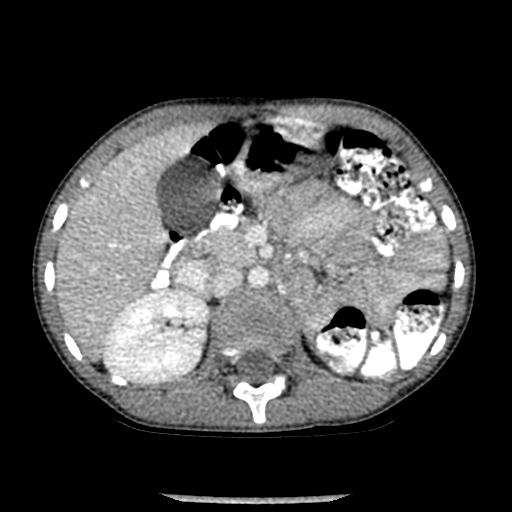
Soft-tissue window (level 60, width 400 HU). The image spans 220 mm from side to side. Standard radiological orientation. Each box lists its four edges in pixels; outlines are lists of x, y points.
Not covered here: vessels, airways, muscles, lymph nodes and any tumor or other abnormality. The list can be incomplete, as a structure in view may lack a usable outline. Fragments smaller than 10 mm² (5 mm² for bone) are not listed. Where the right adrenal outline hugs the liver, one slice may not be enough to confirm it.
Pediatric CT, axial slice, 5-year-old male, with intravenous and oral contrast.
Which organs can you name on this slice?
Spinal canal, liver, gallbladder, stomach, pancreas, duodenum, small intestine, large intestine and right kidney.
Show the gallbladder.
Outline (182, 158) (198, 158) (205, 161) (215, 170) (219, 182) (219, 194) (213, 211) (201, 225) (186, 233) (167, 222) (157, 193) (158, 181) (162, 173); 6.7 cm².
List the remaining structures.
Spinal canal: outline (252, 348) (260, 348) (266, 350) (273, 359) (273, 366) (268, 376) (258, 381) (249, 381) (243, 378) (237, 366) (237, 361) (239, 357) (246, 350)
Liver: outline (201, 120) (215, 122) (159, 173) (155, 183) (155, 200) (164, 230) (163, 247) (155, 270) (147, 287) (113, 315) (102, 341) (101, 356) (93, 362) (70, 334) (57, 300) (56, 257) (68, 217) (90, 184) (122, 151) (162, 129); 30.9 cm²
Stomach: outline (280, 117) (324, 125) (319, 140) (320, 171) (266, 191) (250, 193) (239, 184) (235, 176) (248, 141) (248, 121); 9.5 cm²
Pancreas: outline (230, 231) (239, 232) (253, 246) (255, 250) (255, 258) (250, 265) (246, 267) (234, 267) (230, 264) (216, 260) (206, 251) (205, 243) (210, 236); 2.6 cm²
Duodenum: outline (191, 250) (202, 251) (211, 259) (213, 272) (211, 277) (210, 292) (208, 295) (197, 295) (182, 289) (173, 282) (173, 273) (178, 260) (186, 252); 2.7 cm²
Small intestine: outline (311, 177) (318, 178) (370, 211) (372, 217) (366, 245) (386, 260) (395, 259) (410, 238) (442, 228) (450, 254) (445, 287) (438, 289) (416, 284) (405, 289) (395, 297) (390, 314) (376, 325) (372, 324) (366, 309) (358, 301) (338, 302) (324, 315) (308, 342) (287, 287) (274, 279) (278, 249) (267, 227) (253, 212) (251, 199); 30.4 cm²
Large intestine: outline (225, 119) (238, 120) (247, 131) (243, 149) (233, 170) (233, 178) (245, 195) (241, 223) (237, 229) (209, 233) (185, 247) (174, 262) (169, 284) (161, 289) (151, 290) (150, 285) (167, 244) (166, 228) (173, 228) (182, 235) (191, 234) (211, 218) (218, 206) (221, 195) (218, 171) (207, 159) (188, 150) (207, 131); outline (417, 287) (439, 292) (445, 300) (446, 311) (429, 346) (412, 368) (384, 379) (351, 378) (332, 370) (314, 351) (312, 338) (315, 331) (340, 304) (360, 306) (375, 328) (391, 317) (402, 294); outline (334, 123) (357, 126) (381, 136) (408, 166) (417, 188) (437, 212) (438, 225) (410, 236) (394, 257) (380, 254) (368, 241) (374, 220) (372, 211) (361, 200) (333, 186) (325, 177) (322, 141) (326, 129); 39.4 cm²
Right kidney: outline (169, 289) (193, 294) (207, 306) (205, 340) (195, 366) (176, 379) (151, 384) (137, 383) (110, 371) (104, 362) (103, 348) (118, 312) (134, 300); 14.6 cm²
Bones: left=44, top=262, right=54, bottom=290; left=53, top=204, right=67, bottom=230; left=64, top=334, right=81, bottom=359; left=113, top=376, right=125, bottom=383; outline (277, 377) (282, 378) (284, 386) (278, 395) (270, 398) (265, 403) (265, 420) (261, 423) (257, 423) (254, 420) (252, 410) (249, 404) (245, 400) (237, 397) (233, 393) (233, 391) (241, 382) (245, 382) (253, 388) (258, 388) (266, 383) (273, 383); left=420, top=178, right=431, bottom=191; left=430, top=334, right=445, bottom=354; left=441, top=206, right=455, bottom=229; left=454, top=261, right=464, bottom=287
Skin surface: outline (202, 96) (313, 96) (374, 106) (396, 118) (419, 140) (453, 187) (469, 225) (475, 256) (475, 288) (469, 318) (457, 345) (442, 367) (425, 384) (387, 411) (350, 425) (271, 433) (156, 428) (131, 421) (102, 402) (72, 376) (50, 345) (34, 302) (32, 260) (40, 222) (55, 189) (78, 158) (127, 116) (165, 100)